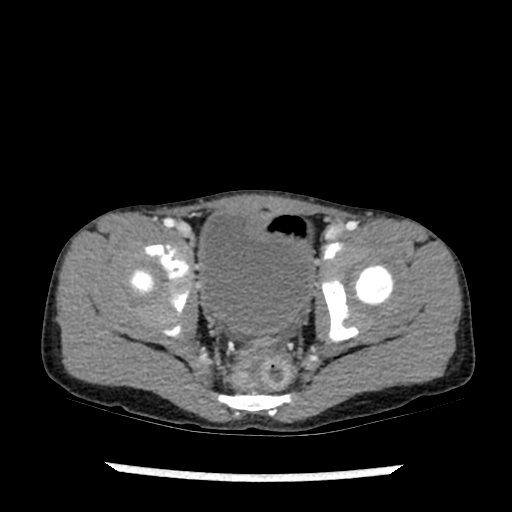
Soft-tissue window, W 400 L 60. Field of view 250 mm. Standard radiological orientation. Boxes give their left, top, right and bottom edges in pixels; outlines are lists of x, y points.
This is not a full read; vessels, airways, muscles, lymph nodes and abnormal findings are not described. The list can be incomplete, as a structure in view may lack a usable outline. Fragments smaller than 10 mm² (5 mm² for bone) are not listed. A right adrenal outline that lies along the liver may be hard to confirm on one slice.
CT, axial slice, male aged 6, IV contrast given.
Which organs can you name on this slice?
Right femoral head, urinary bladder, rectum, small intestine and left femoral head.
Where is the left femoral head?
At left=356, top=266, right=392, bottom=303.
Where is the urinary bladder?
Outline (232, 209) (258, 213) (257, 232) (261, 236) (298, 242) (312, 251) (311, 293) (293, 321) (282, 330) (266, 334) (245, 333) (225, 322) (202, 300) (199, 265) (202, 233) (214, 213).
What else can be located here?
Right femoral head: left=131, top=270, right=154, bottom=293
Rectum: outline (260, 337) (271, 337) (279, 342) (291, 362) (293, 369) (291, 382) (287, 387) (276, 391) (241, 391) (230, 382) (234, 363) (242, 348) (249, 341)
Small intestine: left=258, top=212, right=315, bottom=244
Other bones: outline (158, 244) (163, 247) (163, 252) (165, 254) (169, 252) (167, 247) (169, 246) (171, 250) (175, 251) (171, 259) (181, 260) (187, 265) (187, 271) (183, 275) (180, 277) (170, 278) (168, 271) (160, 261) (161, 257) (157, 254) (150, 255) (146, 252) (146, 247); left=165, top=326, right=179, bottom=335; left=172, top=291, right=187, bottom=311; left=218, top=395, right=290, bottom=410; left=269, top=409, right=275, bottom=414; outline (335, 280) (338, 281) (343, 287) (345, 293) (347, 316) (342, 320) (342, 325) (345, 328) (354, 327) (358, 332) (355, 335) (346, 339) (336, 341) (333, 340) (329, 335) (331, 325) (330, 314) (322, 289) (322, 285) (325, 282) (332, 282); left=324, top=243, right=340, bottom=258
Skin surface: outline (235, 190) (289, 192) (382, 210) (409, 218) (430, 230) (453, 252) (466, 280) (474, 346) (474, 363) (469, 377) (455, 389) (385, 413) (292, 434) (219, 432) (166, 423) (91, 403) (59, 386) (47, 372) (42, 358) (42, 325) (52, 273) (69, 239) (95, 218) (118, 208) (161, 204)